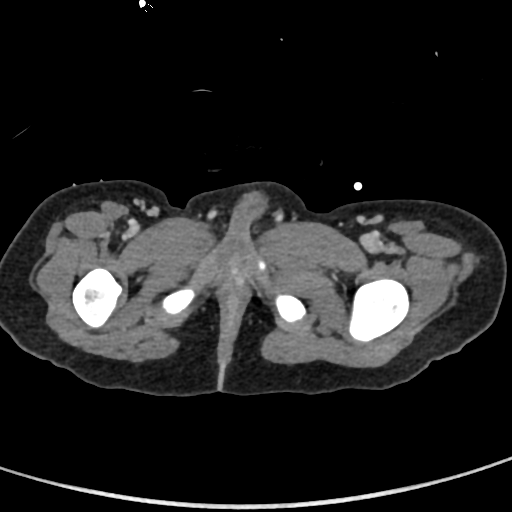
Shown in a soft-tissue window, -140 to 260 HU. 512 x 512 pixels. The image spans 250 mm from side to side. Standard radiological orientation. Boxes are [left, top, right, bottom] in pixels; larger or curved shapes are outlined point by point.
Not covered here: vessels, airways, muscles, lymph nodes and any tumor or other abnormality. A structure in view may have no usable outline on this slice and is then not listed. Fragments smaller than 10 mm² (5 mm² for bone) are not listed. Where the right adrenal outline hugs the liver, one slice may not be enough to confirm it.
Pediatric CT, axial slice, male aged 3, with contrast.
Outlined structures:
| Organ or tissue | Where |
|---|---|
| Upper right femur | [72, 268, 122, 328] |
| Upper left femur | outline 384,279 396,280 404,287 408,298 408,311 404,318 386,333 368,341 357,339 349,332 356,291 363,284 |
| Remaining bones | [164, 290, 193, 313]; [260, 262, 264, 268]; [277, 296, 304, 321] |
| Body surface (skin) | outline 100,180 143,182 162,192 178,208 205,192 260,180 288,188 309,210 317,213 360,200 411,198 443,202 474,214 492,229 510,261 510,280 497,314 480,335 414,377 384,389 349,389 329,393 269,392 259,395 223,392 172,397 100,387 28,353 1,333 0,328 1,250 50,195 69,186 |